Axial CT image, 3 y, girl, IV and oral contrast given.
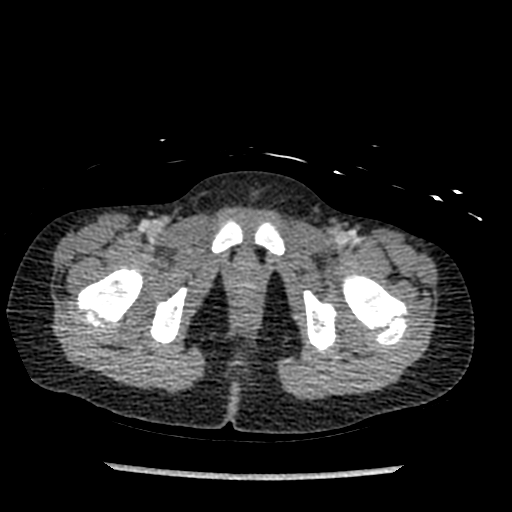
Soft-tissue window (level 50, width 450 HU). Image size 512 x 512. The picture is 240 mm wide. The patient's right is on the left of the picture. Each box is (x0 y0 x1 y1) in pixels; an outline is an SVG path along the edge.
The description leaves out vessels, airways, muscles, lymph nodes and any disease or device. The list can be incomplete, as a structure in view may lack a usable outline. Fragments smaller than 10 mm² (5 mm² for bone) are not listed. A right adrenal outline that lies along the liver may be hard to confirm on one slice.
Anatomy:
| Organ or tissue | Where |
|---|---|
| Urinary bladder | (230 245 260 270) |
| Rectum | (228 276 259 323) |
| Right proximal femur | outline M120 268L137 270L142 275L141 288L130 306L110 326L100 330L92 329L81 318L78 308V295L86 286Z |
| Left proximal femur | outline M356 275L372 280L405 306L407 313L405 330L394 343L389 345L379 343L350 307L345 296L343 282L346 277Z |
| Other bones | outline M181 288H184L186 290V294L182 305V314L179 323L180 326L175 337L171 341L163 344L160 341H157L152 336L150 331L153 324L152 322L155 316V311L161 302H165Z; (212 221 242 253); (255 223 284 255); (303 291 336 350) |
| Outer skin contour | outline M236 170H261L288 176L339 210L391 224L443 250L455 263L465 282L473 312V348L460 379L447 392L424 405L338 429L304 434H256L232 429H191L149 423L118 415L39 384L19 351L7 304L20 262L41 230L60 216L76 210L166 202L206 178Z |